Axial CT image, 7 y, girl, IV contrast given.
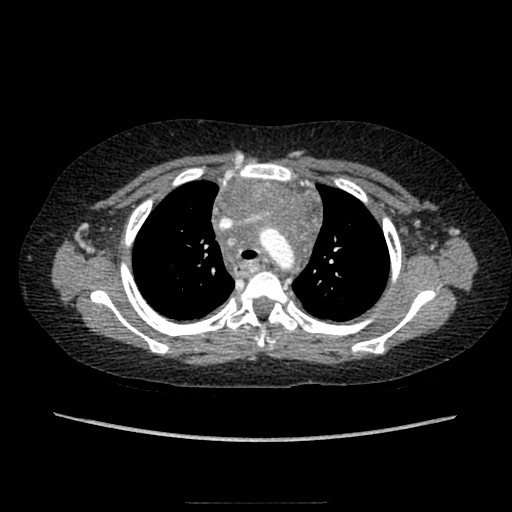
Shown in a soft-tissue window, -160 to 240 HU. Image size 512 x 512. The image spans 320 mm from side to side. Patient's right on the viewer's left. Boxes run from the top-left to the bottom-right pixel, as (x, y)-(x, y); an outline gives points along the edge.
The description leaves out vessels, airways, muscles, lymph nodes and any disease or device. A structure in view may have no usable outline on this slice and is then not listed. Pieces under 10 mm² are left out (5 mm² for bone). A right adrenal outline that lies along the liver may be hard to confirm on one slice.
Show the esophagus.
At (233, 263)-(259, 276).
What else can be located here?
Spinal canal: (253, 299)-(272, 316)
Right lung: outline (195, 181) (211, 182) (217, 187) (210, 221) (223, 265) (233, 280) (233, 288) (222, 303) (206, 314) (176, 319) (157, 311) (144, 297) (134, 276) (132, 253) (136, 236) (152, 211) (175, 189)
Left lung: outline (319, 185) (346, 192) (366, 208) (381, 230) (389, 256) (387, 279) (379, 297) (362, 313) (343, 321) (313, 315) (292, 287) (310, 261) (322, 227) (324, 205)
Bones: outline (97, 290) (101, 290) (108, 296) (119, 314) (133, 328) (144, 336) (161, 344) (164, 344) (167, 347) (166, 351) (163, 353) (159, 351) (153, 351) (145, 339) (123, 324) (111, 308) (103, 303) (93, 301) (90, 295) (92, 292); outline (122, 266) (126, 267) (145, 303) (156, 314) (172, 324) (188, 325) (209, 318) (220, 312) (232, 298) (236, 310) (240, 310) (243, 302) (241, 295) (246, 290) (250, 280) (262, 272) (268, 272) (275, 276) (286, 300) (281, 302) (266, 295) (248, 297) (257, 320) (254, 325) (249, 322) (232, 328) (228, 326) (226, 320) (221, 327) (199, 334) (169, 335) (151, 326) (136, 311) (124, 288) (121, 276); outline (147, 201) (151, 202) (149, 212) (135, 233) (132, 240) (128, 244) (125, 242) (125, 237) (130, 218) (136, 209); outline (191, 169) (199, 169) (202, 172) (198, 177) (189, 179) (178, 184) (174, 184) (175, 179) (180, 174); (240, 164)-(290, 180); outline (290, 302) (292, 302) (294, 306) (301, 312) (323, 323) (340, 323) (344, 326) (352, 326) (357, 324) (363, 325) (354, 332) (347, 334) (308, 335) (300, 324) (290, 330) (279, 320) (272, 322) (269, 316) (277, 303) (281, 306) (285, 314) (294, 321) (295, 320) (295, 318) (287, 310) (288, 304); outline (336, 180) (347, 180) (353, 183) (365, 194) (366, 199) (363, 200) (338, 186) (336, 184); outline (427, 290) (431, 290) (435, 294) (434, 296) (422, 304) (408, 321) (383, 342) (383, 350) (380, 353) (376, 353) (372, 350) (370, 351) (365, 349) (358, 349) (355, 351) (352, 349) (354, 345) (360, 342) (378, 338) (391, 331) (407, 315) (416, 297) (421, 292); outline (385, 219) (388, 220) (393, 226) (400, 245) (401, 262) (399, 272) (396, 277) (393, 276) (392, 261) (383, 230) (383, 222)
Skin surface: outline (180, 118) (259, 125) (354, 120) (397, 130) (433, 148) (460, 172) (510, 237) (510, 297) (501, 314) (473, 345) (454, 358) (402, 379) (372, 385) (199, 389) (123, 379) (79, 363) (44, 330) (24, 302) (18, 263) (26, 233) (57, 178) (84, 152) (129, 128)